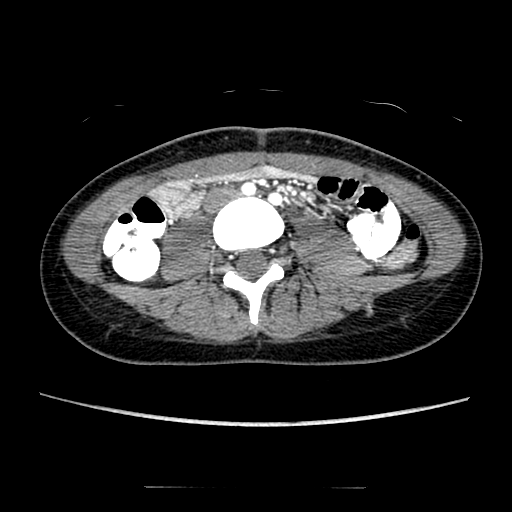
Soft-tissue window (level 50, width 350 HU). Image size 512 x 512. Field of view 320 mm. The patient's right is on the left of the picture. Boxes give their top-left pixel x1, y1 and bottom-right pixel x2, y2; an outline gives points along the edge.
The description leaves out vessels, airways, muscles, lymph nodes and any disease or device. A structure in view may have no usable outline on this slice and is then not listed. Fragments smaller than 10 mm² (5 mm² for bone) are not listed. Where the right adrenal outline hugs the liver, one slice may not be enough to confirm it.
Axial CT, female, 15 years old, with intravenous and oral contrast.
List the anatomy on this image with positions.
[{"structure": "large intestine", "location": ["outline [143, 194, 150, 194, 158, 203, 166, 216, 167, 228, 154, 240, 160, 249, 156, 276, 150, 281, 138, 283, 123, 279, 116, 274, 112, 259, 104, 255, 102, 243, 114, 219]", "outline [410, 220, 417, 222, 423, 232, 421, 250, 415, 262, 408, 268, 400, 271, 387, 271, 378, 267, 380, 261, 390, 253, 400, 242, 404, 235, 406, 226]"]},
{"structure": "small intestine", "location": ["outline [260, 163, 311, 175, 353, 177, 381, 188, 392, 198, 399, 213, 401, 232, 397, 241, 384, 255, 365, 257, 347, 226, 347, 221, 359, 209, 338, 199, 321, 196, 309, 181, 284, 177, 218, 181, 210, 186, 201, 207, 193, 216, 176, 220, 151, 191, 152, 187, 169, 180, 231, 173]"]},
{"structure": "bones", "location": ["outline [238, 198, 256, 198, 269, 201, 282, 220, 283, 230, 281, 234, 270, 243, 259, 247, 244, 249, 224, 249, 221, 247, 214, 238, 214, 221, 224, 206]", "outline [273, 264, 277, 264, 282, 269, 283, 276, 280, 279, 271, 281, 265, 287, 261, 296, 257, 322, 253, 323, 250, 320, 249, 300, 241, 291, 225, 285, 224, 276, 227, 272, 231, 271, 246, 281, 253, 283, 256, 282]"]},
{"structure": "skin surface", "location": ["outline [222, 126, 288, 126, 336, 134, 398, 158, 445, 187, 472, 217, 482, 247, 479, 282, 462, 317, 440, 339, 419, 351, 389, 361, 358, 365, 131, 365, 104, 357, 76, 340, 51, 312, 41, 285, 42, 246, 56, 215, 81, 188, 119, 162, 174, 138]"]}]